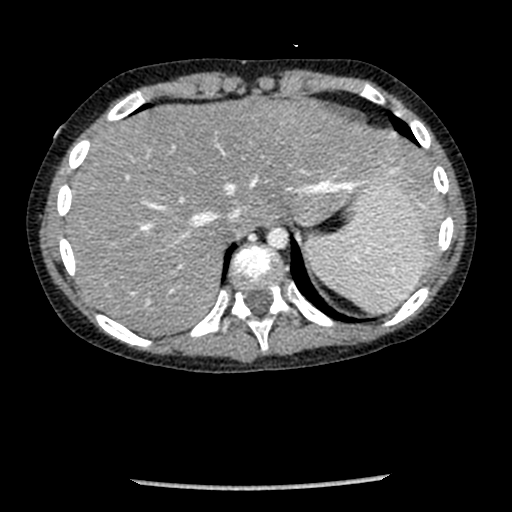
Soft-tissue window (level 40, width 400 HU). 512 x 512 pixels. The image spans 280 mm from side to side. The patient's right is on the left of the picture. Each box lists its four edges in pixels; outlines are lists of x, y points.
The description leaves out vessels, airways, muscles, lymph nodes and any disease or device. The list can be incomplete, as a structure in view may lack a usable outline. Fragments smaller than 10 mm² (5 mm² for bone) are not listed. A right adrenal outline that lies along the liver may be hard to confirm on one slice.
Pediatric CT, axial slice, 9-year-old girl.
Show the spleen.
Outline (382, 181) (398, 185) (413, 204) (425, 231) (426, 255) (419, 279) (409, 295) (394, 308) (373, 313) (319, 278) (306, 255) (304, 239) (309, 231) (331, 234) (341, 228) (346, 223) (344, 213) (350, 202) (368, 186); area 32.2 cm².
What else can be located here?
Vertebral canal: left=245, top=288, right=271, bottom=313
Left lung: outline (294, 245) (296, 245) (299, 251) (301, 262) (303, 264) (303, 269) (316, 295) (315, 299) (311, 299) (299, 289) (292, 274) (292, 249); left=393, top=118, right=412, bottom=138; area 2.4 cm²
Esophagus: left=262, top=206, right=288, bottom=226; area 1.3 cm²
Liver: outline (248, 98) (279, 98) (315, 104) (356, 124) (394, 135) (418, 150) (429, 162) (442, 203) (436, 252) (431, 263) (425, 270) (428, 235) (416, 205) (399, 183) (381, 179) (367, 184) (333, 213) (310, 226) (296, 223) (284, 205) (271, 203) (264, 206) (257, 224) (227, 241) (215, 301) (199, 321) (186, 329) (150, 333) (108, 315) (87, 297) (78, 283) (69, 233) (74, 181) (91, 149) (107, 130) (151, 108); area 150.0 cm²
Bone: left=57, top=185, right=71, bottom=215; left=59, top=239, right=74, bottom=275; left=69, top=140, right=89, bottom=168; outline (98, 315) (105, 316) (117, 322) (133, 334) (149, 341) (150, 343) (146, 346) (142, 346) (131, 344) (117, 338) (107, 332) (98, 323) (96, 318) (96, 316); outline (137, 92) (140, 93) (144, 100) (142, 103) (119, 119) (110, 120) (108, 118) (108, 114) (118, 103); outline (223, 290) (227, 295) (227, 301) (219, 316) (217, 329) (200, 336) (193, 336) (191, 334) (192, 330) (213, 309) (218, 300) (220, 292); left=232, top=292, right=250, bottom=318; left=234, top=246, right=273, bottom=278; outline (264, 320) (272, 321) (267, 331) (266, 349) (262, 349) (255, 332) (248, 323) (252, 321) (262, 322); left=270, top=286, right=288, bottom=313; outline (292, 283) (300, 295) (311, 306) (322, 313) (331, 321) (331, 325) (321, 325) (308, 319) (302, 313) (297, 305) (286, 297) (288, 287); left=361, top=84, right=383, bottom=102; outline (422, 288) (427, 290) (427, 295) (422, 303) (405, 318) (396, 323) (385, 325) (395, 316) (402, 306) (418, 290); outline (415, 120) (422, 124) (429, 134) (430, 144) (428, 147) (424, 147) (418, 141) (412, 131) (411, 123); left=433, top=166, right=448, bottom=193; left=438, top=218, right=453, bottom=249
Body surface (skin): outline (197, 58) (358, 60) (391, 74) (427, 104) (446, 127) (465, 161) (476, 208) (475, 243) (467, 275) (455, 301) (438, 321) (410, 339) (359, 357) (311, 367) (245, 373) (201, 373) (141, 363) (105, 351) (66, 326) (38, 279) (26, 231) (30, 192) (52, 139) (66, 119) (94, 91) (115, 76) (141, 66)